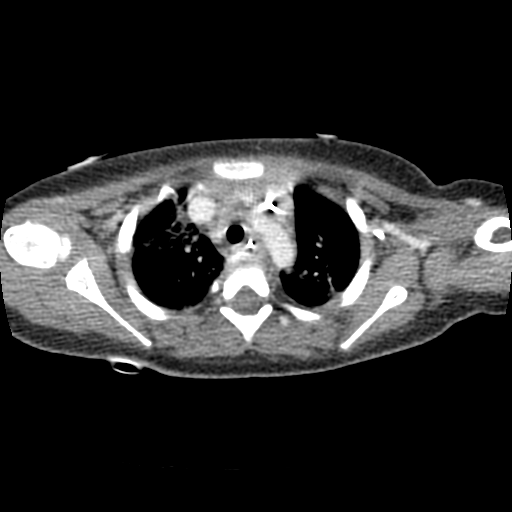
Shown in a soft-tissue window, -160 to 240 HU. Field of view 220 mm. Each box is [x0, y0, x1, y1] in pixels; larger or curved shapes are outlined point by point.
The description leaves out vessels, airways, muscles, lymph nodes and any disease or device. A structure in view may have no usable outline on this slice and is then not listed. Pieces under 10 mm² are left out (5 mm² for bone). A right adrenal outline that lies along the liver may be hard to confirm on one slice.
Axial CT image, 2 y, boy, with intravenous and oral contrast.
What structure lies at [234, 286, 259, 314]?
Spinal canal.
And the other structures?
Right lung: outline 165,202 171,203 169,222 161,231 162,236 167,236 166,241 176,240 188,254 196,251 198,242 205,238 221,259 220,267 207,285 205,293 199,299 179,306 155,301 145,293 134,273 138,248 135,242 136,232 142,221 with a hole 151,236 161,246 158,248 154,245 146,251 140,243
Left lung: outline 298,188 312,192 339,208 348,217 357,235 358,256 353,274 340,289 335,287 332,277 327,274 327,291 325,299 320,302 292,296 283,282 290,275 303,280 309,274 307,269 297,267 294,200
Esophagus: [242, 235, 261, 253]
Bones: [3, 221, 71, 268]; outline 84,258 86,259 88,267 91,270 98,289 107,304 123,320 148,340 150,342 149,345 144,344 131,331 122,325 102,307 90,301 76,291 68,288 65,280 68,272 80,260; outline 136,206 138,206 138,211 136,216 135,227 131,236 130,245 126,251 122,252 118,249 117,245 119,232 125,217; outline 130,284 140,295 161,309 166,317 164,319 159,320 153,319 142,312 132,301 128,293 127,287; [158, 186, 173, 200]; [214, 162, 263, 179]; outline 266,304 271,306 271,311 248,340 244,337 243,333 220,311 220,308 228,307 240,315 255,315; [223, 265, 269, 299]; [290, 307, 319, 320]; outline 367,259 370,261 368,277 361,293 352,303 342,305 341,304 343,299 343,293; outline 395,285 404,288 407,293 405,299 399,304 390,307 384,311 346,348 343,348 341,345 376,312 386,294; [346, 199, 368, 232]; [474, 216, 510, 252]
Skin surface: outline 313,135 335,136 382,148 438,180 475,179 496,187 510,207 507,211 511,222 510,301 493,313 466,319 429,341 402,351 328,371 277,377 178,377 45,351 26,343 14,332 1,304 1,209 25,187 98,155 202,140